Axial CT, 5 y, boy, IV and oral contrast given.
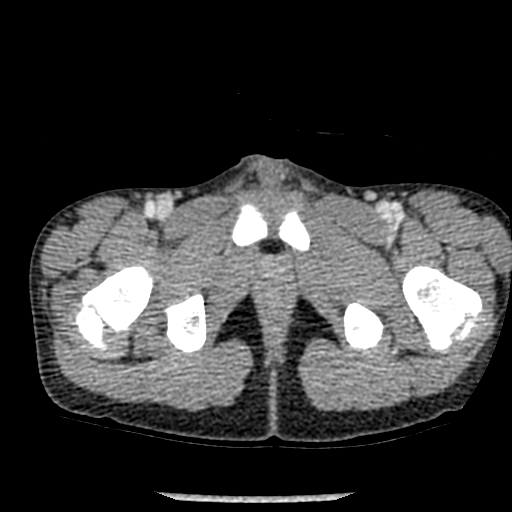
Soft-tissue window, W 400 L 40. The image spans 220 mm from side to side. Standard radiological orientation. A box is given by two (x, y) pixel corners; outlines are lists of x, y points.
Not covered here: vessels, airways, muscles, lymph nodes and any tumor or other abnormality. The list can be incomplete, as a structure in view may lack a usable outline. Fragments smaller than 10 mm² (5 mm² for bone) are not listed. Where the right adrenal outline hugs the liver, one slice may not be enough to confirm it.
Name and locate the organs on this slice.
| Label | Position |
|---|---|
| Right proximal femur | outline (130, 267) (142, 268) (151, 280) (151, 288) (145, 306) (123, 329) (115, 329) (104, 322) (98, 343) (86, 338) (76, 325) (82, 298) (110, 276) |
| Prostate | (257, 253)-(292, 283) |
| Rectum | (261, 294)-(288, 340) |
| Left proximal femur | outline (419, 266) (431, 268) (469, 288) (478, 295) (481, 302) (481, 310) (475, 321) (458, 339) (443, 349) (432, 346) (422, 323) (403, 292) (407, 275) |
| Other bones | (166, 295)-(206, 352); (232, 204)-(267, 245); (279, 212)-(309, 250); (344, 303)-(383, 348) |
| Outer skin contour | outline (257, 155) (285, 159) (348, 184) (425, 182) (456, 186) (488, 198) (510, 217) (510, 304) (479, 379) (458, 407) (418, 425) (342, 441) (235, 442) (172, 435) (84, 416) (64, 409) (50, 397) (38, 369) (29, 297) (31, 256) (48, 221) (66, 206) (92, 194) (120, 188) (190, 185) (208, 179) (244, 158) |